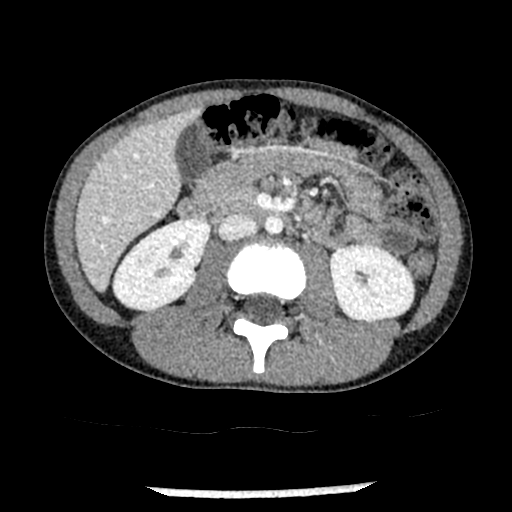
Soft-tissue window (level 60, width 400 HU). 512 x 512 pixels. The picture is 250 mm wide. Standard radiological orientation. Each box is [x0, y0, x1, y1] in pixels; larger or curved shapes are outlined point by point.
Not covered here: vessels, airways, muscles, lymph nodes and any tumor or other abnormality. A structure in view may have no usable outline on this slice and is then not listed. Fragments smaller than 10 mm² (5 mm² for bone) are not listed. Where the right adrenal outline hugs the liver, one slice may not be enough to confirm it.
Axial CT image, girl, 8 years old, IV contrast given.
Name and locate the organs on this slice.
| Structure | Location |
|---|---|
| Spinal canal | [245, 293, 281, 325] |
| Liver | outline 199,106 203,107 200,114 175,136 173,158 181,185 174,203 163,217 127,243 110,274 107,288 98,292 83,270 75,231 78,200 88,173 97,160 125,135; 26.8 cm² |
| Gallbladder | [175, 120, 208, 184]; 4.0 cm² |
| Pancreas | [224, 186, 255, 203]; 1.1 cm² |
| Duodenum | outline 185,198 204,202 233,203 261,209 274,209 289,216 291,219 291,224 286,225 279,215 272,214 265,219 263,225 261,226 248,214 234,212 225,215 220,220 217,229 214,231 206,219 200,217 183,218 178,215 178,206; 3.9 cm² |
| Small intestine | outline 268,152 323,156 359,170 371,178 383,193 384,200 379,208 382,225 411,235 416,242 415,247 401,255 371,241 360,240 345,243 331,251 312,241 296,225 302,222 295,210 299,195 308,186 312,199 323,206 333,204 341,209 329,230 330,236 342,233 347,224 348,194 341,181 328,172 312,173 283,195 277,194 293,184 292,178 288,174 277,175 274,172 266,179 271,183 279,180 280,186 269,192 261,192 263,181 255,178 250,185 228,187 220,200 198,199 192,195 194,185 214,165 236,161 243,154; outline 319,116 340,117 354,122 364,127 373,135 373,143 369,146 361,147 357,151 355,159 317,149 288,144 295,138 307,138 311,136 318,129 320,124; 26.5 cm² |
| Large intestine | outline 256,93 274,94 297,114 316,117 316,129 309,135 292,137 282,142 233,145 220,153 214,152 210,147 208,131 201,114 212,104; [359, 135, 395, 168]; outline 391,167 411,168 420,173 429,184 440,222 440,234 435,239 422,241 409,232 390,228 383,223 381,209 391,194 391,181 385,171; [406, 248, 435, 279]; 22.3 cm² |
| Right kidney | outline 183,219 204,220 210,231 203,255 193,269 196,273 193,283 177,299 159,308 135,310 127,307 116,297 112,288 121,261 147,235; 14.5 cm² |
| Left kidney | outline 356,243 380,247 395,256 406,268 415,287 415,296 405,313 388,319 362,321 352,319 342,311 334,291 330,257 336,250; 12.7 cm² |
| Bones | outline 252,244 263,244 270,247 276,247 279,244 298,255 305,273 305,286 298,295 291,299 285,299 265,291 239,293 231,287 228,282 228,270 239,252; outline 239,318 243,318 253,324 260,326 280,323 288,330 285,338 274,340 268,346 264,355 264,370 261,373 257,373 253,370 254,355 248,339 244,335 235,333 233,330 234,323 |
| Skin surface | outline 212,80 303,80 338,88 404,123 442,161 467,211 472,243 471,271 465,296 452,322 439,339 412,362 377,381 343,391 279,393 184,387 148,377 119,364 93,346 65,316 52,293 46,273 44,227 52,191 67,160 98,128 140,102 181,86 |